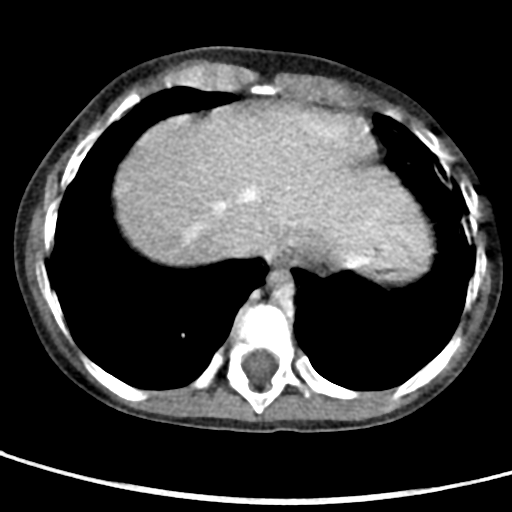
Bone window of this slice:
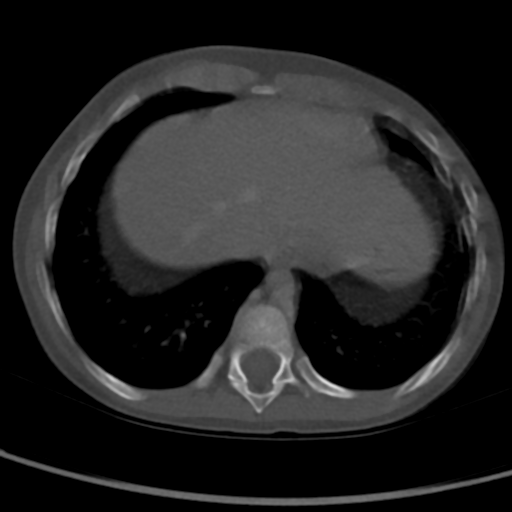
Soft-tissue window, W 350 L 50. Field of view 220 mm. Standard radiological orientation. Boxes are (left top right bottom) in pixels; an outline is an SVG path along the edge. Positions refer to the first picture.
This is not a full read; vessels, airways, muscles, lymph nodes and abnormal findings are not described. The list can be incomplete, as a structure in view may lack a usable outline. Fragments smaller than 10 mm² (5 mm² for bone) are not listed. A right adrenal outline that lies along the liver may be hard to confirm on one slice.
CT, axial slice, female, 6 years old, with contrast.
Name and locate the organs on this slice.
The right lung is at outline M180 88L225 94L231 98L217 105L157 119L129 144L105 183L97 209L101 253L112 269L113 279L131 295L160 292L196 272L234 261L247 260L258 264L263 270V277L237 308L225 338L201 372L184 385L155 389L138 387L117 377L93 360L78 344L49 267L56 245V226L62 201L88 153L113 124L145 100Z. Liver: outline M218 109L227 116L293 137L348 164L386 169L412 197L427 226L430 258L425 269L414 276V258L406 247L393 240L377 241L333 254L322 251L307 236H282L274 238L268 249L258 255L195 263H168L139 249L124 232L116 209L115 182L122 163L142 137L160 123L179 116L204 115Z. Heart: outline M244 100L299 102L356 114L368 126L375 141L376 153L367 161L343 159L293 135L225 112L229 105Z. The spinal canal is at outline M257 351H263L268 353L272 356L276 363L275 373L272 377L265 381H255L248 377L244 371L243 364L245 358L249 354Z. The esophagus is at (274 237 311 252). The left lung is at outline M449 209L453 213L459 249L463 248V240L471 258L469 274L457 302L455 323L441 348L404 381L382 389L345 387L319 373L302 348L294 327L302 291L299 272L322 280L345 311L362 324L378 326L391 322L420 301L428 277L442 255L444 216Z; outline M382 128H385L402 138L409 139L429 161L433 170L434 177H430L427 175L411 159L401 157L395 152L391 151L380 132Z. The stomach is at outline M379 243H395L402 246L413 260L414 267L412 272L401 279L384 280L341 264L340 258L343 253Z. Bones at outline M42 267L45 272V278L48 284L49 292L53 296H55L57 303L59 305L60 318L65 331L62 329L56 320L45 296V281Z; (44 203 56 247); outline M93 132L98 133L80 161L72 178L69 181L65 180L62 183L66 167L68 165L75 147L80 141Z; outline M90 363L94 364L104 372L145 396L139 400H129L121 397L105 386L90 372L86 366V364Z; outline M133 94H135L138 97V100L125 108L117 117L110 120L113 113L120 105Z; (196 354 221 387); outline M259 305L272 306L284 315L293 353L290 369L299 384L286 383L258 413L232 386L227 376L233 349L239 343H247L239 333L242 317L250 308Z with a hole M254 347H266L280 359L278 370L271 380L272 388L262 394L252 392L248 388L247 378L240 366L241 356Z; (252 86 274 93); outline M304 356L307 358L311 367L321 377L337 386L354 392L356 395L351 398H339L324 393H320L312 389L300 373V370L297 366V362Z; outline M458 338L459 344L450 356L447 363L440 371L427 382L415 389L403 393L397 397H394L398 389L403 384L420 372L452 341Z; outline M425 131L431 133L437 141L438 148L447 155V171L440 163L435 152L421 139L417 133L418 132L421 134Z; (462 185 477 235); (467 255 485 304). Skin surface at outline M206 46L300 52L333 60L379 78L428 111L475 171L499 223L503 256L501 292L490 327L470 362L451 385L416 411L374 427L325 433H241L171 425L124 413L98 400L67 377L43 347L23 301L13 257L16 215L28 182L62 132L111 80L148 59Z.